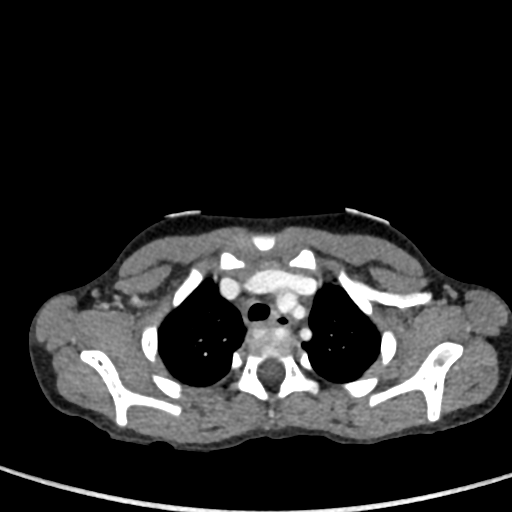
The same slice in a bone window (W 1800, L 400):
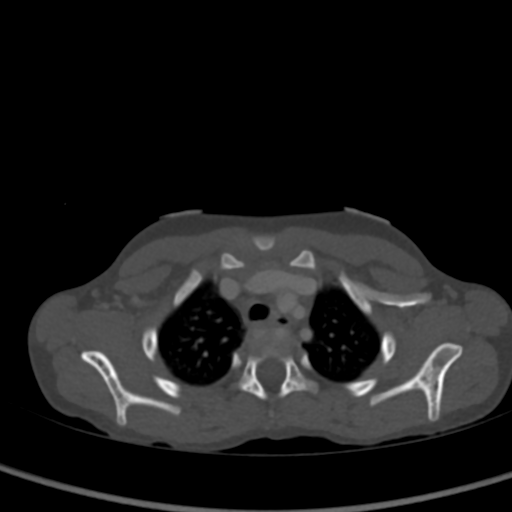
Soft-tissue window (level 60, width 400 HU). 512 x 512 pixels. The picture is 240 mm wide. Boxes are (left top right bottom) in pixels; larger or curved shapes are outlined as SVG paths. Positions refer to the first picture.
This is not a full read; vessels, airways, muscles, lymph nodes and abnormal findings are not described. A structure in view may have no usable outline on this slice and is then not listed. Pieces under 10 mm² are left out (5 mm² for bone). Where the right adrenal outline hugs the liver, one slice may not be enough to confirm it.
Axial CT, female, 3 years old, contrast given.
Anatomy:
Vertebral canal at (257 359 284 386). Right lung: outline M207 279L238 311L245 332L240 346L232 354L228 371L209 385L197 386L181 381L168 370L158 350V331L164 319Z. Left lung at outline M326 286L340 288L379 336L377 355L356 378L349 381H333L318 373L303 347L314 334L309 322L314 300L318 292Z. The esophagus is at (266 313 291 327). Bone: outline M85 350H98L104 353L115 368L123 387L130 392L178 406L180 412L175 415L153 406L131 404L126 409V423L120 425L116 421L114 399L105 382L97 370L83 361L80 357L81 353Z; (142 327 157 361); (153 376 180 398); (173 270 201 305); (221 252 244 269); (232 353 241 367); outline M249 356L260 358L264 356L256 366V377L267 395L265 399H261L252 393L244 391L238 386V383L242 377Z; (253 237 273 250); outline M288 356L292 358L304 378L306 380L313 382L316 385L315 392L308 389L292 391L283 397L279 396L280 387L286 376L285 365L281 358Z; (289 250 315 269); (301 353 309 368); outline M342 272L348 278L360 296L371 305L370 313H366L361 309L342 285L339 279V276Z; (345 378 376 397); outline M445 342L460 345L462 347V353L452 363L445 374L440 411L435 420L432 421L427 416L426 398L420 389L405 391L372 406L370 405V398L373 395L384 392L411 378L429 354L438 345Z; (381 332 395 364). Body surface (skin): outline M338 210H359L388 222L441 271L482 286L510 302V392L488 413L448 433L401 437L371 445H348L313 436H296L264 438L219 451H186L111 437L57 409L44 394L32 366L28 345L36 313L53 296L80 286L103 272L136 236L157 220L176 212L290 216Z.